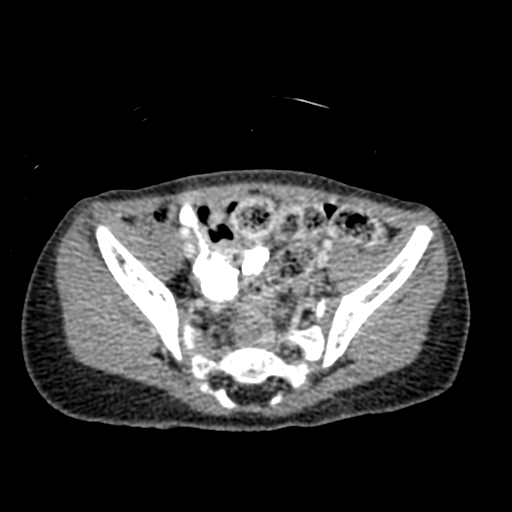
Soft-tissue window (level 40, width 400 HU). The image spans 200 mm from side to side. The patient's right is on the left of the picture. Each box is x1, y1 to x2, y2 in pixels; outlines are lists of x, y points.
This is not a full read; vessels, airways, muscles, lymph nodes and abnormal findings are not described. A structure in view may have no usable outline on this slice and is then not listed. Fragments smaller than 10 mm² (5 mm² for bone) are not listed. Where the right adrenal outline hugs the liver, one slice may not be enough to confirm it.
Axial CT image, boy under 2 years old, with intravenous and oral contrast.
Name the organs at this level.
Large intestine, small intestine and rectum.
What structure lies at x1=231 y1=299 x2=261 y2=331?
Rectum.
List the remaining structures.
Large intestine: x1=140 y1=203 x2=177 y2=225; outline [243, 195, 269, 196, 289, 203, 319, 199, 358, 207, 379, 218, 387, 227, 389, 237, 385, 242, 373, 245, 324, 237, 312, 269, 281, 298, 278, 309, 268, 314, 242, 293, 238, 281, 260, 275, 270, 258, 270, 248, 261, 243, 247, 247, 241, 264, 234, 265, 205, 240, 194, 215, 194, 206, 203, 200, 222, 201]
Small intestine: outline [184, 203, 191, 207, 195, 224, 204, 242, 233, 267, 239, 268, 243, 265, 248, 250, 262, 246, 267, 249, 267, 259, 256, 275, 241, 275, 237, 278, 238, 292, 231, 301, 222, 303, 211, 301, 202, 296, 192, 282, 189, 269, 198, 250, 198, 244, 191, 228, 179, 220, 180, 209]
Bones: outline [100, 226, 107, 228, 172, 295, 178, 317, 177, 337, 180, 359, 166, 346, 155, 326, 110, 271, 96, 236]; x1=184 y1=325 x2=193 y2=348; outline [242, 348, 263, 349, 271, 352, 286, 365, 298, 366, 305, 364, 308, 371, 304, 375, 303, 382, 294, 386, 289, 378, 282, 375, 270, 374, 260, 381, 246, 382, 238, 380, 231, 373, 215, 366, 211, 367, 203, 377, 197, 377, 192, 370, 192, 358, 196, 355, 219, 365, 227, 355]; x1=209 y1=390 x2=233 y2=407; x1=288 y1=326 x2=323 y2=360; outline [419, 225, 426, 226, 432, 234, 411, 273, 366, 318, 344, 351, 325, 367, 323, 363, 328, 337, 341, 299, 390, 264, 405, 247]
Skin surface: outline [258, 168, 315, 173, 421, 204, 443, 221, 461, 257, 470, 309, 465, 352, 453, 382, 438, 395, 396, 411, 316, 426, 258, 432, 119, 426, 78, 419, 51, 405, 39, 391, 26, 366, 21, 319, 27, 286, 38, 256, 65, 214, 80, 201, 107, 191, 147, 186, 205, 172]